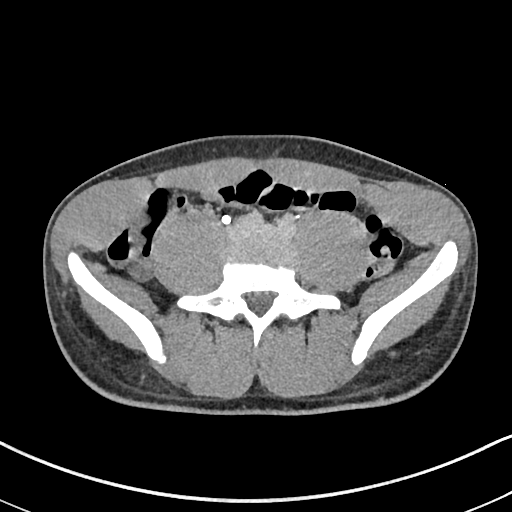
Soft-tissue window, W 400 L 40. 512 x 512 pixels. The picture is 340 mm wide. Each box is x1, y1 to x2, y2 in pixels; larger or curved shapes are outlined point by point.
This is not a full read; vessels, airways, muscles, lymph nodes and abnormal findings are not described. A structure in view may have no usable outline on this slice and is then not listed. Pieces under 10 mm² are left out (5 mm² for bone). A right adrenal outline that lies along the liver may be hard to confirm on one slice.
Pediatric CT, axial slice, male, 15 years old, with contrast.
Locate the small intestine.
Outline [255, 168, 266, 170, 278, 182, 314, 191, 350, 189, 357, 198, 355, 211, 353, 213, 324, 210, 269, 212, 256, 205, 248, 209, 224, 207, 201, 197, 202, 190, 232, 184].
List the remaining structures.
Large intestine: outline [158, 186, 183, 193, 188, 199, 188, 204, 186, 207, 168, 214, 157, 230, 152, 244, 153, 274, 146, 280, 137, 281, 124, 268, 116, 268, 108, 261, 106, 247, 110, 240, 142, 211, 146, 197]; outline [372, 212, 375, 213, 392, 232, 402, 239, 404, 246, 397, 264, 393, 269, 380, 277, 365, 281, 363, 279, 363, 271, 371, 259, 367, 247, 372, 237, 365, 230, 363, 221, 364, 218]
Skeleton: outline [72, 252, 77, 255, 88, 271, 104, 288, 137, 310, 151, 322, 161, 342, 162, 354, 165, 357, 162, 363, 148, 355, 139, 338, 118, 315, 90, 295, 76, 282, 68, 266, 68, 256]; outline [227, 263, 262, 264, 275, 269, 281, 266, 293, 270, 294, 281, 303, 290, 332, 295, 338, 299, 339, 307, 315, 308, 296, 318, 281, 312, 265, 327, 255, 345, 252, 325, 243, 313, 237, 313, 227, 320, 206, 311, 188, 310, 178, 305, 178, 300, 183, 296, 204, 295, 216, 290, 223, 281, 223, 268] with a hole [259, 290, 278, 293, 271, 307, 261, 317, 250, 311, 240, 297, 246, 291]; outline [448, 241, 453, 242, 457, 250, 457, 261, 453, 271, 393, 316, 374, 338, 366, 356, 358, 364, 355, 364, 352, 361, 352, 352, 367, 318, 412, 285, 430, 266]
Outer skin contour: outline [226, 134, 295, 134, 330, 140, 420, 174, 443, 186, 461, 201, 471, 217, 477, 238, 475, 298, 457, 353, 428, 387, 408, 399, 380, 407, 309, 415, 208, 415, 122, 405, 96, 393, 74, 372, 55, 339, 44, 295, 42, 248, 54, 210, 79, 185, 126, 160, 180, 142]